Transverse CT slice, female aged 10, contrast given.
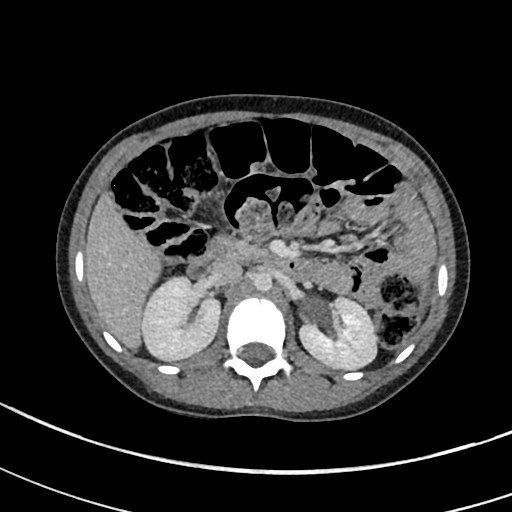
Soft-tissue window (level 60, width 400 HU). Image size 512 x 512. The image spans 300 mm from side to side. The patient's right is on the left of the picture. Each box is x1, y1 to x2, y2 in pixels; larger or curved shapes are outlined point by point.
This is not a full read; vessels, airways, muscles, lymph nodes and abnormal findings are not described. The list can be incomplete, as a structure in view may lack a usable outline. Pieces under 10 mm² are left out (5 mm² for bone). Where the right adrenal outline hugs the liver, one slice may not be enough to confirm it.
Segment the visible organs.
- Liver: outline [104, 191, 122, 223, 160, 262, 160, 273, 142, 305, 140, 346, 137, 349, 125, 346, 109, 330, 88, 289, 85, 269, 87, 231, 94, 208]; about 24.2 cm² on this slice
- Large intestine: outline [262, 116, 291, 116, 333, 128, 383, 154, 400, 168, 404, 178, 390, 195, 346, 195, 331, 211, 321, 215, 310, 238, 276, 236, 259, 244, 234, 232, 224, 220, 221, 204, 231, 185, 223, 181, 198, 203, 190, 217, 209, 232, 206, 253, 185, 263, 166, 266, 121, 219, 108, 190, 111, 177, 131, 157, 157, 141, 224, 122]; outline [391, 271, 402, 272, 409, 276, 415, 286, 421, 305, 421, 325, 402, 345, 393, 351, 389, 351, 379, 344, 375, 327, 375, 317, 380, 308, 378, 283, 384, 273]; about 101.9 cm² on this slice
- Right kidney: outline [176, 275, 185, 276, 191, 283, 193, 304, 186, 320, 188, 323, 194, 320, 200, 304, 207, 297, 218, 299, 221, 310, 215, 337, 205, 348, 188, 358, 165, 362, 156, 359, 148, 351, 141, 333, 141, 319, 151, 294]; about 16.8 cm² on this slice
- Duodenum: outline [219, 234, 231, 236, 233, 238, 232, 243, 234, 248, 241, 255, 256, 254, 266, 249, 281, 258, 292, 259, 302, 257, 309, 259, 313, 262, 313, 273, 308, 280, 300, 282, 287, 273, 268, 265, 246, 267, 234, 260, 227, 259, 213, 264, 204, 276, 198, 279, 190, 278, 187, 274, 188, 265, 206, 256, 212, 240]; about 8.0 cm² on this slice
- Pancreas: x1=234 y1=239 x2=260 y2=254
- Spinal canal: outline [250, 342, 263, 343, 267, 345, 270, 349, 269, 359, 264, 364, 254, 367, 249, 365, 243, 359, 243, 349]
- Left kidney: outline [338, 296, 357, 302, 371, 319, 375, 333, 377, 353, 374, 359, 364, 367, 353, 371, 336, 369, 320, 361, 302, 345, 298, 337, 298, 330, 305, 321, 316, 324, 329, 339, 334, 337, 339, 326, 338, 318, 332, 308, 332, 300]; about 12.6 cm² on this slice
- Small intestine: outline [403, 181, 410, 182, 418, 194, 437, 241, 425, 315, 415, 282, 402, 270, 387, 270, 379, 276, 376, 283, 378, 304, 374, 309, 367, 308, 353, 297, 315, 285, 313, 277, 320, 259, 349, 259, 368, 247, 387, 242, 393, 236, 392, 229, 385, 223, 317, 236, 324, 218, 346, 197, 390, 196]; about 31.1 cm² on this slice
- Skeleton: x1=76 y1=253 x2=83 y2=280; x1=104 y1=332 x2=121 y2=351; x1=158 y1=366 x2=178 y2=374; outline [248, 298, 269, 300, 281, 313, 284, 325, 281, 356, 290, 367, 288, 372, 281, 367, 274, 374, 263, 377, 256, 390, 247, 376, 239, 374, 232, 366, 225, 365, 233, 357, 227, 337, 230, 316, 235, 307] with a hole [250, 341, 260, 341, 271, 346, 276, 351, 276, 357, 261, 367, 250, 367, 235, 356, 236, 350]; x1=344 y1=372 x2=362 y2=380; x1=396 y1=345 x2=413 y2=362; x1=438 y1=266 x2=447 y2=294
- Outer skin contour: outline [222, 94, 323, 98, 373, 112, 403, 129, 429, 154, 459, 205, 469, 245, 469, 284, 459, 321, 447, 342, 422, 371, 396, 394, 360, 415, 336, 423, 309, 425, 253, 416, 203, 419, 164, 411, 130, 391, 95, 358, 64, 309, 56, 277, 56, 238, 66, 199, 85, 166, 108, 140, 133, 122, 186, 100]